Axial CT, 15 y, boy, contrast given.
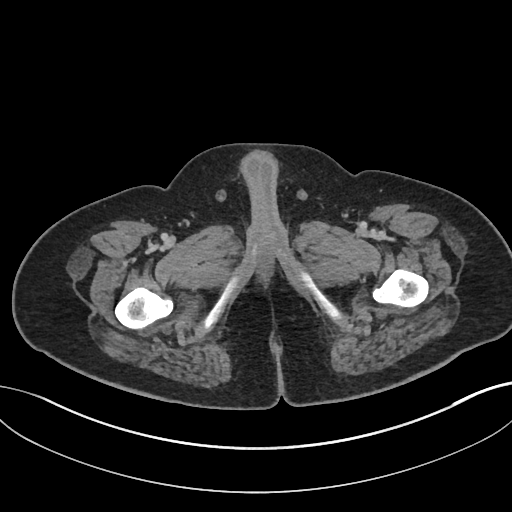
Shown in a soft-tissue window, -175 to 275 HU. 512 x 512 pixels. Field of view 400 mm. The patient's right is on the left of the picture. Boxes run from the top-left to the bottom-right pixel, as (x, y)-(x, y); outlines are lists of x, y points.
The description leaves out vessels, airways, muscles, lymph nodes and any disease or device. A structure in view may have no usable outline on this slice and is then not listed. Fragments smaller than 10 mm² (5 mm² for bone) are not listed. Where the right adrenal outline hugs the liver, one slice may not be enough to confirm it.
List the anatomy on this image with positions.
- Right proximal femur: (115, 288)-(171, 328); 9.4 cm²
- Left proximal femur: (373, 270)-(428, 306); 8.8 cm²
- Other bones: outline (229, 284) (231, 285) (221, 305) (218, 308) (219, 310) (215, 314) (213, 321) (207, 327) (205, 324) (206, 319) (226, 291); outline (305, 275) (310, 278) (311, 282) (317, 290) (336, 310) (337, 315) (332, 315) (329, 312) (328, 308) (325, 306) (315, 291) (308, 285) (309, 282) (304, 278)
- Skin surface: outline (226, 144) (307, 146) (324, 153) (351, 172) (390, 172) (432, 184) (465, 199) (487, 217) (510, 246) (511, 330) (470, 349) (431, 373) (387, 391) (321, 405) (298, 406) (280, 402) (253, 411) (203, 409) (129, 393) (82, 375) (32, 347) (14, 321) (12, 289) (18, 269) (36, 240) (73, 211) (129, 188) (163, 186) (192, 158)